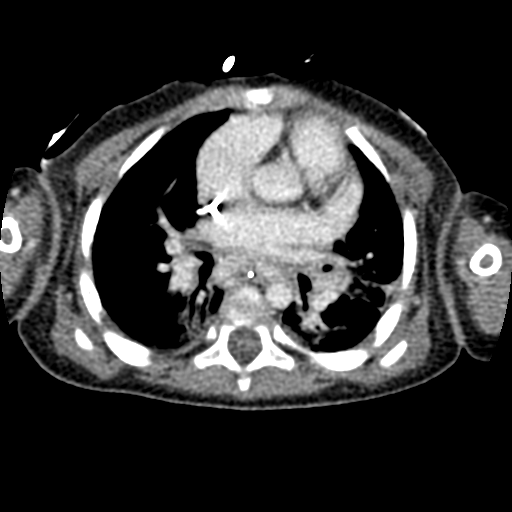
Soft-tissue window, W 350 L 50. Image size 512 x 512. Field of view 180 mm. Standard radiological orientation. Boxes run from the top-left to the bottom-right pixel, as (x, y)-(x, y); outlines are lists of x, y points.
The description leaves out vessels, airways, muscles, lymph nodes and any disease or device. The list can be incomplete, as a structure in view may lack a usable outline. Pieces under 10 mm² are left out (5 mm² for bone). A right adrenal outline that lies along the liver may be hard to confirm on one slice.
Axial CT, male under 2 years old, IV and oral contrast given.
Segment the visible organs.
The spinal canal is at outline (243, 325) (254, 329) (261, 336) (263, 346) (256, 357) (245, 362) (234, 359) (226, 347) (226, 339) (228, 335) (235, 328). The right lung is at outline (215, 112) (225, 112) (226, 117) (202, 140) (194, 158) (195, 219) (178, 229) (168, 219) (158, 200) (154, 207) (155, 223) (165, 235) (161, 244) (167, 257) (164, 261) (157, 259) (154, 268) (168, 275) (165, 293) (173, 303) (177, 339) (174, 344) (147, 343) (126, 331) (102, 301) (94, 271) (94, 242) (100, 216) (125, 175) (164, 137) (192, 118); 18.1 cm². Left lung: outline (368, 290) (379, 291) (383, 296) (379, 308) (380, 315) (367, 335) (351, 347) (333, 351) (315, 349) (298, 337) (283, 320) (285, 311) (291, 309) (298, 315) (303, 326) (314, 328) (321, 323) (322, 314) (329, 305) (339, 297) (362, 294); outline (352, 148) (358, 150) (383, 176) (400, 213) (403, 232) (402, 264) (398, 275) (386, 283) (368, 279) (365, 276) (364, 263) (354, 257) (346, 245) (346, 236) (358, 218) (364, 192) (362, 177) (352, 156); 10.3 cm². The heart is at outline (252, 110) (313, 111) (338, 127) (363, 183) (359, 209) (350, 226) (338, 238) (324, 243) (298, 245) (213, 244) (202, 238) (198, 230) (197, 192) (200, 149) (229, 117); 24.1 cm². The esophagus is at (233, 262)-(266, 287). Bones: (1, 216)-(21, 252); (75, 329)-(91, 349); (80, 273)-(101, 321); (82, 198)-(101, 256); outline (107, 332) (116, 334) (124, 339) (145, 348) (148, 351) (148, 363) (146, 365) (140, 366) (133, 365) (122, 360) (108, 345) (104, 336); outline (160, 129) (162, 129) (163, 131) (157, 140) (135, 162) (120, 174) (122, 166) (133, 152) (148, 137); outline (235, 319) (243, 319) (249, 321) (236, 325) (229, 332) (226, 344) (229, 354) (240, 369) (238, 371) (230, 369) (223, 364) (211, 364) (201, 368) (198, 367) (194, 362) (196, 356) (200, 355) (209, 349) (217, 341) (222, 326) (233, 326) (235, 324); (246, 89)-(271, 104); outline (258, 326) (264, 326) (267, 329) (273, 344) (293, 360) (293, 366) (290, 369) (282, 368) (276, 365) (263, 365) (261, 367) (251, 370) (246, 369) (263, 348) (260, 334) (256, 329); (274, 325)-(296, 347); outline (349, 350) (363, 350) (367, 356) (359, 365) (354, 368) (341, 371) (327, 368) (316, 361) (310, 354) (336, 353); outline (351, 127) (356, 127) (363, 138) (371, 146) (384, 167) (388, 178) (346, 133) (346, 130); (374, 303)-(401, 345); (381, 341)-(406, 366); (403, 211)-(416, 287); (470, 243)-(501, 276). Skin surface at outline (255, 73) (330, 78) (390, 104) (421, 127) (466, 190) (484, 194) (510, 210) (511, 282) (507, 301) (510, 310) (492, 344) (488, 360) (478, 360) (462, 349) (449, 368) (409, 389) (354, 403) (283, 410) (209, 408) (85, 389) (58, 379) (36, 362) (1, 309) (1, 303) (4, 303) (0, 282) (0, 222) (4, 208) (1, 200) (15, 178) (30, 165) (64, 146) (109, 110) (163, 85) (188, 80) (208, 82) (227, 75).